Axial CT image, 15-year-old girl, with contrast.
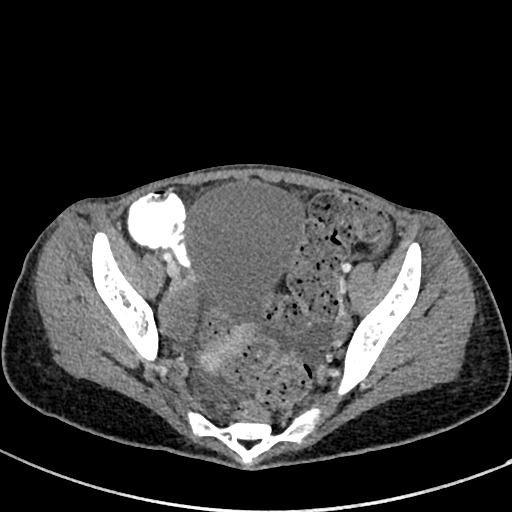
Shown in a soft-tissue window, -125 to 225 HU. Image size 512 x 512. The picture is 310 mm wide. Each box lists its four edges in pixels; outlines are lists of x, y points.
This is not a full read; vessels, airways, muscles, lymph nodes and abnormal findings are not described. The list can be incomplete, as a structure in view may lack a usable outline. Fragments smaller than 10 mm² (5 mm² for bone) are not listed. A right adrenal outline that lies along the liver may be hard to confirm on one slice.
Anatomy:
- Small intestine: outline (153, 188) (171, 190) (180, 197) (183, 203) (185, 251) (190, 263) (189, 268) (180, 263) (169, 249) (143, 248) (128, 233) (127, 214) (131, 202) (140, 194)
- Gonads (ovaries): left=158, top=292, right=198, bottom=342; left=294, top=320, right=332, bottom=365
- Urinary bladder: outline (235, 181) (253, 181) (285, 191) (299, 202) (303, 211) (297, 252) (274, 281) (261, 319) (254, 323) (235, 321) (209, 299) (190, 260) (186, 241) (187, 217) (193, 203) (206, 192)
- Uterus and cervix: outline (237, 325) (255, 326) (247, 343) (229, 356) (222, 363) (219, 371) (216, 374) (213, 375) (204, 371) (198, 361) (198, 356) (200, 353) (207, 348) (226, 339) (232, 333) (232, 328)
- Large intestine: left=199, top=307, right=231, bottom=348; outline (259, 333) (274, 340) (282, 354) (294, 352) (311, 370) (313, 385) (310, 391) (293, 405) (278, 410) (270, 409) (254, 396) (257, 391) (255, 389) (235, 388) (221, 376) (226, 362) (243, 350); outline (324, 191) (353, 194) (383, 211) (391, 221) (391, 238) (378, 254) (372, 252) (364, 241) (356, 242) (349, 249) (337, 271) (340, 299) (334, 317) (314, 319) (295, 333) (280, 331) (265, 322) (266, 310) (274, 294) (292, 291) (286, 277) (304, 241) (309, 222) (309, 202)
- Rectum: left=231, top=399, right=271, bottom=422
- Bones: outline (99, 232) (105, 234) (122, 275) (152, 311) (157, 332) (157, 350) (152, 360) (142, 356) (134, 347) (96, 289) (92, 269) (92, 247) (94, 238); outline (313, 409) (316, 409) (318, 413) (312, 421) (312, 427) (299, 441) (277, 441) (268, 449) (253, 457) (249, 462) (243, 461) (236, 451) (219, 438) (212, 435) (199, 435) (195, 433) (188, 415) (190, 413) (199, 414) (220, 430) (236, 423) (266, 424) (271, 429) (269, 434) (273, 437) (283, 433) (297, 418) with a hole (258, 438) (261, 441) (249, 450) (237, 441) (238, 439); outline (413, 243) (419, 246) (421, 255) (420, 282) (415, 301) (388, 337) (365, 377) (341, 394) (339, 389) (344, 376) (346, 353) (354, 332) (391, 289) (402, 268) (408, 248)
- Skin surface: outline (229, 164) (270, 164) (316, 172) (439, 217) (482, 272) (510, 334) (510, 389) (484, 413) (426, 439) (348, 457) (258, 472) (238, 471) (111, 441) (50, 417) (24, 402) (1, 375) (1, 324) (24, 260) (38, 237) (64, 210) (80, 200) (119, 194) (184, 172)